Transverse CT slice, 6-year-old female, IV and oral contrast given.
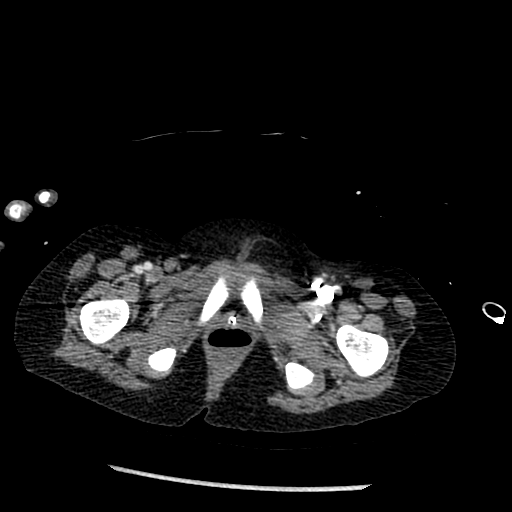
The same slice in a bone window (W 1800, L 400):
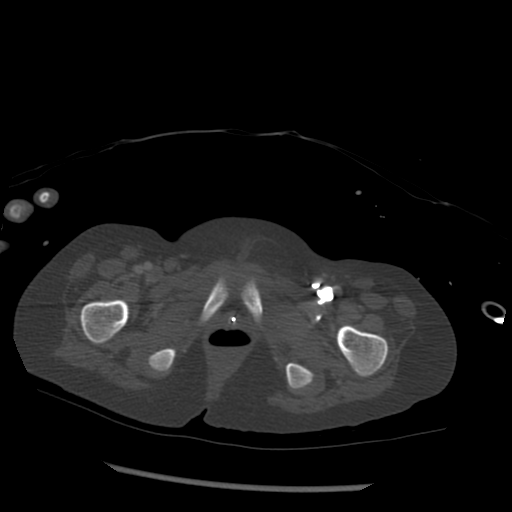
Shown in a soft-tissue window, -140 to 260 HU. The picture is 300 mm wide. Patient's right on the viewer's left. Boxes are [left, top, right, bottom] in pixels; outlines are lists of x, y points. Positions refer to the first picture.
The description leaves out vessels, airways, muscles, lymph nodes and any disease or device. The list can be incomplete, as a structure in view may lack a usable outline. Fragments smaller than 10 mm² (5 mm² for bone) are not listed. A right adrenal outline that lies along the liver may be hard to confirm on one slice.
Structures:
Right proximal femur at [80, 299, 128, 343]. Rectum at [204, 325, 257, 377]. Left proximal femur at [336, 325, 388, 376]. Other bones: [148, 348, 175, 371]; outline 220,278 223,279 225,287 227,288 227,296 216,311 207,320 202,321 201,316 203,306 212,288; [242, 280, 262, 321]; [285, 362, 313, 388]. The skin surface is at outline 220,218 270,222 292,232 325,258 376,262 394,266 411,275 437,303 453,333 455,363 447,382 436,393 400,411 361,423 299,433 266,433 220,427 199,418 175,427 150,425 83,399 39,377 27,367 14,334 18,305 30,283 75,238 97,226 124,224 175,239 201,224.